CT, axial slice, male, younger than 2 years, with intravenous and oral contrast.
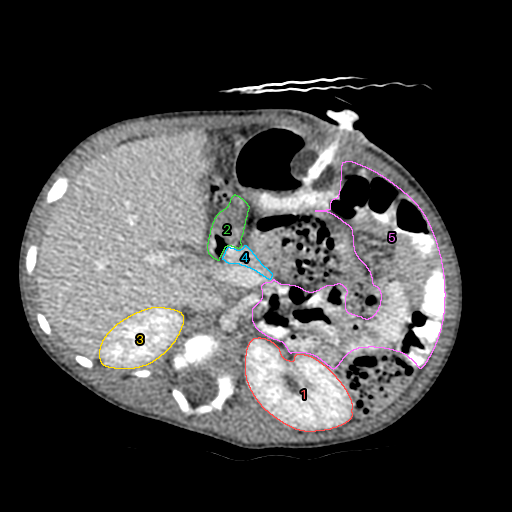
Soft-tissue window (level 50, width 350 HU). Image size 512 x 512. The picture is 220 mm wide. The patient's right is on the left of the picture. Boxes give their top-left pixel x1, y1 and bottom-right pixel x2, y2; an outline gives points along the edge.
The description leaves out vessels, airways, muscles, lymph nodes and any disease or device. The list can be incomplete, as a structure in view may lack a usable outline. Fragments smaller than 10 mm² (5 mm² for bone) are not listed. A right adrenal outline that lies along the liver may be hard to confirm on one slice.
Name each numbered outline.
1: left kidney
2: duodenum
3: right kidney
4: pancreas
5: small intestine
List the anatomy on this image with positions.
The liver is at outline [193, 129, 202, 129, 207, 137, 203, 251, 170, 251, 159, 247, 141, 254, 137, 260, 142, 265, 176, 265, 201, 272, 217, 290, 221, 304, 206, 311, 173, 303, 146, 305, 107, 328, 99, 340, 96, 358, 73, 350, 46, 315, 37, 285, 42, 240, 69, 185, 86, 164, 114, 148, 138, 139, 164, 138]; 49.6 cm². Right kidney at outline [151, 307, 170, 308, 183, 315, 183, 324, 171, 346, 152, 362, 139, 367, 114, 368, 103, 365, 99, 358, 99, 349, 106, 334, 123, 319]; 6.9 cm². Spinal canal at x1=184 y1=371 x2=216 y2=401. Large intestine at x1=205 y1=172 x2=234 y2=209; outline [309, 212, 333, 216, 349, 229, 352, 251, 379, 293, 377, 306, 369, 316, 348, 309, 349, 290, 340, 281, 308, 289, 277, 279, 249, 244, 248, 237, 256, 213]; outline [362, 349, 395, 352, 408, 359, 415, 366, 416, 372, 406, 388, 385, 408, 370, 417, 357, 419, 353, 413, 354, 402, 342, 379, 340, 366, 353, 353]; 22.7 cm². Duodenum at outline [234, 194, 242, 198, 249, 206, 240, 240, 241, 246, 239, 248, 230, 245, 226, 246, 219, 260, 217, 260, 213, 258, 207, 250, 210, 229, 216, 215, 228, 205]; 3.1 cm². Pancreas at outline [244, 245, 246, 245, 260, 262, 272, 273, 270, 279, 266, 278, 249, 267, 238, 263, 228, 263, 222, 259, 227, 247, 239, 250]; 1.4 cm². Stomach: outline [275, 125, 292, 128, 337, 160, 338, 190, 336, 196, 329, 200, 328, 207, 303, 212, 258, 210, 238, 190, 233, 162, 239, 146, 252, 132]; 13.6 cm². Left kidney at outline [258, 337, 273, 342, 287, 360, 292, 361, 296, 354, 304, 354, 325, 365, 351, 399, 351, 418, 330, 429, 304, 431, 283, 423, 265, 410, 250, 390, 245, 375, 247, 346]; 12.4 cm². The small intestine is at outline [345, 161, 377, 172, 406, 193, 425, 215, 435, 237, 444, 275, 444, 313, 435, 346, 421, 368, 399, 351, 369, 346, 352, 350, 333, 369, 312, 354, 290, 353, 281, 341, 259, 331, 252, 321, 252, 308, 262, 297, 261, 285, 273, 279, 309, 292, 340, 283, 347, 290, 345, 308, 349, 313, 367, 319, 378, 309, 381, 294, 354, 251, 351, 228, 329, 212, 315, 211, 329, 209, 331, 200, 338, 196, 341, 165]; 37.9 cm². The bones are at x1=26 y1=246 x2=36 y2=272; x1=39 y1=315 x2=50 y2=332; x1=47 y1=178 x2=67 y2=202; x1=77 y1=357 x2=91 y2=366; x1=173 y1=390 x2=188 y2=411; outline [196, 336, 208, 336, 216, 343, 216, 346, 212, 346, 211, 351, 199, 361, 187, 361, 185, 365, 178, 368, 176, 367, 174, 359, 177, 356, 182, 357, 184, 355, 186, 351, 185, 344, 188, 340]; outline [224, 377, 229, 378, 232, 392, 223, 400, 220, 408, 213, 406, 209, 411, 199, 411, 198, 410, 203, 406, 210, 406, 218, 396, 220, 390, 218, 380]. The skin surface is at outline [262, 109, 298, 110, 310, 114, 341, 130, 359, 133, 388, 154, 427, 195, 447, 231, 457, 259, 461, 309, 455, 338, 441, 370, 421, 398, 399, 418, 356, 439, 314, 447, 275, 445, 253, 448, 135, 413, 105, 399, 66, 372, 39, 343, 24, 310, 19, 264, 28, 220, 53, 172, 81, 142, 102, 129, 133, 118, 172, 112].